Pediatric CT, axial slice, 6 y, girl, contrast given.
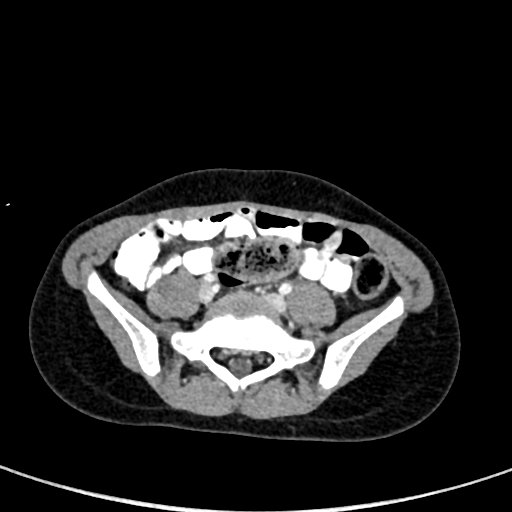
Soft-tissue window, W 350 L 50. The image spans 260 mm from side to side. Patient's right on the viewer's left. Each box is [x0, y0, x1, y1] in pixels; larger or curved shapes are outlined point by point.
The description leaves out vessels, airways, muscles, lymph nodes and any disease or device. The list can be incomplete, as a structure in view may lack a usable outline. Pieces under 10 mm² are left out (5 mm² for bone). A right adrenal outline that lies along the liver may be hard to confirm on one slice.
Outlined structures:
- Small intestine: outline 239,206 335,222 364,237 371,249 353,262 351,283 344,292 332,291 301,275 298,269 303,259 302,247 296,239 283,234 263,234 253,238 216,234 208,239 177,235 159,253 158,265 169,254 208,244 212,249 210,263 213,270 194,275 178,267 144,290 138,289 130,277 117,273 116,260 122,242 151,220 159,217 200,218; 27.3 cm²
- Large intestine: outline 116,248 118,249 118,251 114,262 114,271 118,276 127,277 131,280 133,284 133,289 131,291 128,291 120,287 114,281 112,268 109,263 109,257; outline 269,235 286,236 296,241 302,252 299,265 289,274 267,283 234,288 222,287 217,280 212,263 213,248 225,241 243,241; [352, 252, 388, 299]; 14.3 cm²
- Bones: outline 92,273 96,274 108,293 128,313 154,334 157,341 157,358 159,364 159,370 154,375 149,375 142,369 132,340 127,331 112,312 88,289 88,279; outline 228,314 242,320 256,315 264,316 290,337 310,341 313,353 305,361 282,368 243,388 239,385 234,391 204,362 189,359 172,344 175,333 195,332 215,317 with a hole 213,346 265,350 274,356 274,362 269,367 238,380 209,356 209,349; outline 397,297 402,301 402,312 380,326 364,339 354,350 337,382 331,387 325,388 319,380 324,368 328,348 336,341 353,333 370,322
- Skin surface: outline 209,168 278,169 315,176 359,198 427,247 443,272 459,327 459,361 455,377 432,413 405,431 375,440 279,440 112,423 74,409 53,392 34,362 28,327 34,294 61,240 82,221 158,182